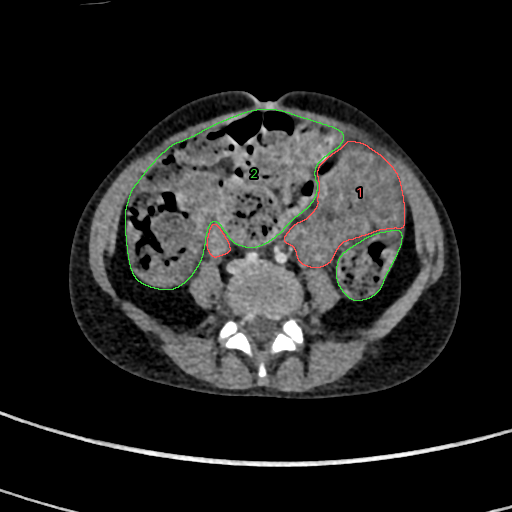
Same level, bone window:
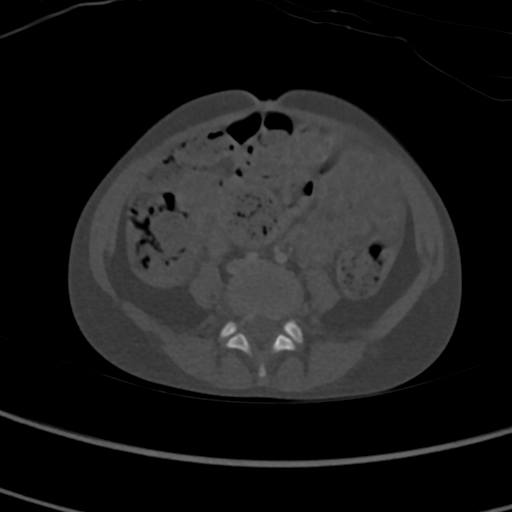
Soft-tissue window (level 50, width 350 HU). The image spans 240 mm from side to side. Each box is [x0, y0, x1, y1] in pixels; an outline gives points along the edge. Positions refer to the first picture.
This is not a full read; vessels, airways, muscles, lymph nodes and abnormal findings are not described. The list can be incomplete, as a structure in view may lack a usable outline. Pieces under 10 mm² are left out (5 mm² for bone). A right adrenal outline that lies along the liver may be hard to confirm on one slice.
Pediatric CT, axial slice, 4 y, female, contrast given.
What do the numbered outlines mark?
1: small bowel
2: large bowel
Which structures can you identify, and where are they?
Large bowel: outline 256,109 282,110 342,132 340,145 315,168 317,190 313,201 279,234 256,247 234,243 213,221 207,229 201,260 184,283 173,289 158,289 138,281 130,268 125,235 125,209 134,185 172,144 218,122; outline 390,230 401,232 401,244 380,289 366,299 353,300 349,298 338,285 336,278 336,266 339,257 364,238
Small bowel: [206, 224, 230, 257]; outline 347,141 367,145 393,167 403,195 404,225 344,241 330,262 310,267 298,260 294,248 284,241 284,236 316,207 318,167
Bone: [220, 322, 236, 337]; [226, 333, 249, 353]; outline 291,320 296,324 301,331 301,342 294,341 294,349 283,349 279,351 274,351 272,346 275,339 279,334 283,334 285,336 287,335 283,327 287,322
Body surface (skin): outline 228,91 243,92 262,100 273,100 295,91 313,91 344,100 382,126 409,154 434,188 447,212 457,242 460,298 455,324 446,344 436,358 413,377 379,393 342,399 218,395 165,385 134,375 108,360 84,335 72,308 68,275 74,233 86,204 116,163 161,119 188,102